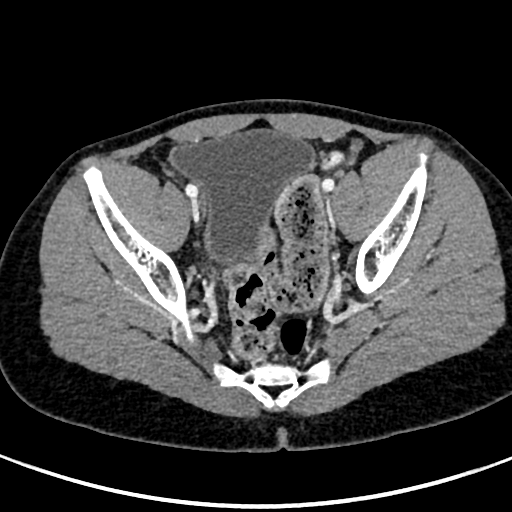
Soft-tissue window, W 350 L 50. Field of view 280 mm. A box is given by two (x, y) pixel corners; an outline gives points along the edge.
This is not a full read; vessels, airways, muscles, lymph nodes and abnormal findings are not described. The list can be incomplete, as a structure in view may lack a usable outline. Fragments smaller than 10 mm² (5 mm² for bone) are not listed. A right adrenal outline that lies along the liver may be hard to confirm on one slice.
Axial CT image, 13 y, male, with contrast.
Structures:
[{"structure": "urinary bladder", "location": ["outline (255, 128) (280, 132) (309, 143) (315, 151) (314, 164) (310, 171) (293, 177) (280, 190) (267, 219) (257, 256) (251, 263) (214, 261) (206, 248) (206, 193) (196, 181) (173, 167) (171, 154) (177, 146)"]},
{"structure": "large intestine", "location": ["outline (333, 150) (342, 152) (345, 159) (339, 168) (320, 178) (331, 258) (331, 278) (325, 297) (311, 313) (287, 313) (281, 318) (276, 326) (274, 352) (270, 360) (245, 363) (236, 357) (232, 348) (226, 286) (222, 279) (224, 268) (251, 266) (258, 260) (270, 218) (285, 187) (292, 180) (315, 172) (322, 156)"]},
{"structure": "rectum", "location": ["outline (292, 317) (307, 319) (309, 323) (307, 347) (298, 359) (286, 358) (282, 354) (278, 346) (278, 326) (285, 319)"]},
{"structure": "bones", "location": ["outline (92, 167) (101, 173) (105, 188) (130, 225) (174, 263) (184, 289) (185, 311) (191, 338) (188, 337) (182, 321) (155, 300) (106, 233) (84, 178) (84, 174)", "outline (324, 361) (327, 361) (329, 367) (327, 380) (306, 388) (283, 406) (278, 405) (275, 401) (284, 391) (293, 385) (292, 383) (259, 383) (257, 386) (273, 401) (273, 405) (270, 407) (266, 406) (251, 392) (241, 386) (221, 385) (221, 378) (215, 373) (214, 369) (215, 366) (224, 367) (239, 375) (268, 365) (307, 371) (316, 364) with a hole (252, 373) (255, 378) (252, 384) (248, 384) (242, 380) with a hole (300, 375) (307, 375) (311, 378) (315, 375) (317, 378) (298, 387) (296, 378)", "outline (421, 154) (426, 157) (423, 163) (426, 183) (415, 227) (389, 275) (381, 285) (366, 293) (360, 289) (356, 281) (359, 250) (366, 238) (388, 214) (412, 174) (421, 165)"]},
{"structure": "skin surface", "location": ["outline (252, 98) (312, 100) (392, 119) (429, 124) (452, 136) (510, 188) (509, 401) (465, 419) (360, 445) (318, 451) (212, 453) (129, 441) (59, 423) (27, 405) (1, 379) (1, 244) (50, 175) (71, 154) (99, 140) (191, 108)"]}]